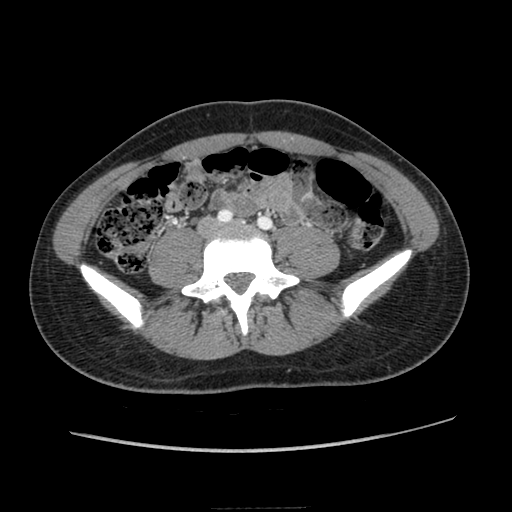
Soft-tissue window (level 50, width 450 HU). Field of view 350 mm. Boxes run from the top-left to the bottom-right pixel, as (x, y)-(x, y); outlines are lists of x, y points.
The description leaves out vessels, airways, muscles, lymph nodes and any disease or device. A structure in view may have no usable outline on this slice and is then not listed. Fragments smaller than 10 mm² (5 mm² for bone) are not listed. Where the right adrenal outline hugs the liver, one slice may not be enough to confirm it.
Pediatric CT, axial slice, female, 15 years old, contrast-enhanced.
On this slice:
- Large intestine: outline (144, 176) (157, 186) (164, 206) (164, 215) (154, 232) (152, 250) (147, 263) (135, 273) (126, 273) (111, 258) (98, 251) (94, 235) (102, 212) (108, 208) (115, 208) (128, 185); outline (325, 157) (339, 158) (351, 164) (382, 194) (385, 228) (379, 240) (370, 249) (358, 250) (348, 244) (349, 211) (326, 195) (314, 180) (314, 165) (319, 159)
- Small intestine: outline (236, 145) (272, 147) (308, 160) (316, 193) (346, 211) (345, 226) (339, 231) (331, 231) (310, 221) (286, 224) (275, 210) (268, 207) (247, 216) (239, 216) (226, 208) (211, 209) (207, 202) (194, 209) (168, 211) (158, 184) (146, 173) (149, 168) (167, 161) (193, 160)
- Skeleton: outline (82, 265) (93, 269) (138, 301) (142, 320) (142, 323) (138, 327) (134, 326) (108, 300) (92, 288) (82, 273); outline (253, 237) (259, 237) (269, 245) (271, 261) (278, 271) (293, 275) (299, 280) (284, 287) (274, 298) (256, 292) (246, 313) (248, 329) (244, 334) (231, 302) (224, 294) (205, 302) (200, 297) (184, 294) (182, 289) (201, 277) (204, 250) (211, 241) (218, 238) (221, 241) (249, 240) with a hole (240, 271) (251, 272) (255, 277) (247, 289) (238, 295) (224, 281) (224, 276); outline (406, 250) (410, 250) (410, 255) (407, 261) (393, 275) (371, 291) (350, 315) (344, 315) (342, 297) (346, 287) (357, 279) (373, 271) (394, 256)
- Outer skin contour: outline (275, 99) (307, 102) (344, 116) (405, 158) (442, 194) (461, 233) (469, 268) (465, 304) (447, 340) (419, 365) (381, 381) (340, 386) (257, 387) (204, 395) (120, 389) (91, 379) (65, 363) (42, 337) (32, 313) (29, 294) (34, 249) (44, 220) (57, 198) (81, 174) (128, 138) (171, 113) (208, 102)